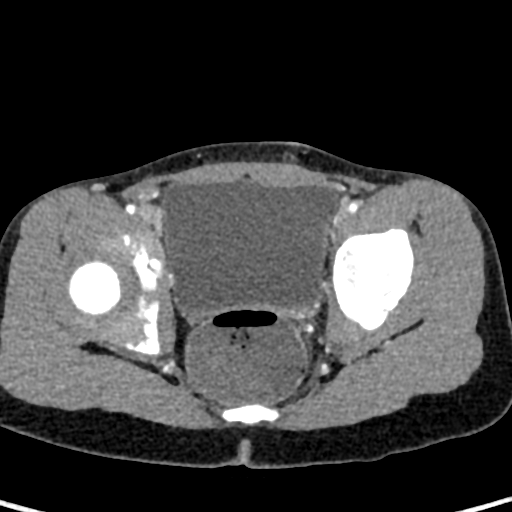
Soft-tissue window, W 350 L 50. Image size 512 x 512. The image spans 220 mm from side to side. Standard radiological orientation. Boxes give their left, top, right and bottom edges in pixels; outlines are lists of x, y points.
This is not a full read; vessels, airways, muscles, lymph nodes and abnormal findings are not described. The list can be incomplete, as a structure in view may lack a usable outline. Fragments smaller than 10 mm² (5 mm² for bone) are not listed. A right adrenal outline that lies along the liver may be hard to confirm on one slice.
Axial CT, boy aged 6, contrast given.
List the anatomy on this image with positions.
- Upper right femur: outline (89, 262) (101, 262) (109, 266) (116, 274) (119, 285) (119, 296) (115, 303) (110, 308) (100, 313) (90, 313) (83, 310) (75, 303) (70, 293) (72, 275) (78, 268)
- Bladder: outline (228, 178) (331, 182) (337, 186) (339, 199) (327, 233) (322, 291) (310, 309) (291, 312) (268, 306) (244, 306) (199, 317) (186, 315) (180, 310) (174, 294) (165, 240) (164, 193) (171, 184) (178, 182)
- Rectum: outline (242, 308) (266, 308) (282, 314) (297, 329) (303, 343) (307, 359) (305, 374) (296, 388) (279, 401) (224, 405) (199, 392) (189, 379) (185, 350) (190, 334) (213, 316)
- Remaining bones: outline (142, 249) (145, 251) (149, 258) (156, 260) (160, 265) (155, 280) (155, 284) (152, 288) (147, 288) (142, 284) (140, 276) (134, 264) (134, 259) (137, 253); outline (152, 305) (155, 305) (157, 307) (155, 326) (157, 333) (158, 350) (155, 353) (146, 353) (136, 349) (136, 346) (146, 339) (144, 328) (147, 323) (147, 320) (141, 315) (140, 312) (143, 308) (147, 308); outline (244, 406) (261, 406) (273, 411) (276, 414) (276, 416) (273, 419) (261, 419) (253, 422) (229, 420) (224, 416) (226, 411); outline (391, 229) (402, 230) (407, 236) (413, 258) (411, 274) (404, 293) (383, 321) (367, 329) (349, 317) (338, 302) (334, 288) (336, 254) (344, 242) (353, 236) (380, 234)
- Body surface (skin): outline (266, 140) (298, 142) (357, 163) (428, 176) (454, 188) (478, 209) (491, 231) (510, 289) (510, 294) (507, 293) (511, 313) (510, 413) (477, 433) (416, 451) (369, 462) (288, 470) (194, 469) (131, 462) (65, 449) (1, 429) (1, 228) (33, 199) (64, 184) (120, 172) (197, 146)